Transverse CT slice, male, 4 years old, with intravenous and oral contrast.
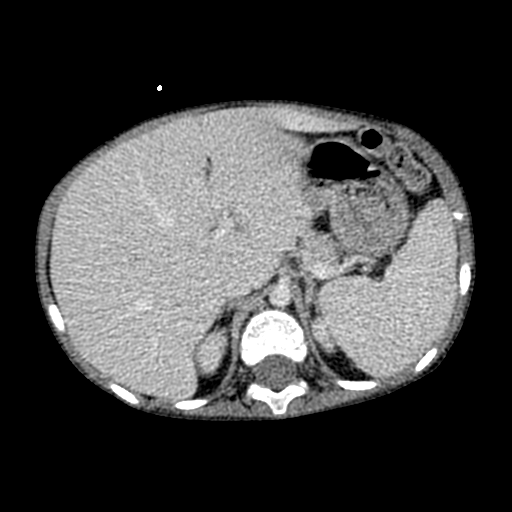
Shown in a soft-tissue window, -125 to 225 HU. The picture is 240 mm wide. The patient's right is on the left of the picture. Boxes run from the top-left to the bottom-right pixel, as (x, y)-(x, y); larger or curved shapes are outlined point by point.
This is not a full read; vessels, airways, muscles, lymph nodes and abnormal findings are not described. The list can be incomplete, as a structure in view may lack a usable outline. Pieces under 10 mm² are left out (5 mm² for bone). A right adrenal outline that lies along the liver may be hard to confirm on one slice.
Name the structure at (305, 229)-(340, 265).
Pancreas.
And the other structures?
Liver: outline (244, 107) (294, 109) (360, 125) (352, 131) (327, 134) (287, 130) (300, 141) (299, 193) (312, 212) (304, 234) (259, 288) (246, 294) (228, 294) (223, 298) (217, 318) (193, 353) (197, 389) (190, 398) (172, 399) (132, 390) (89, 364) (70, 342) (50, 278) (52, 236) (58, 204) (66, 189) (86, 168) (118, 146) (175, 120)
Right kidney: (194, 326)-(226, 375)
Spinal canal: (255, 355)-(295, 389)
Stomach: outline (321, 137) (338, 137) (355, 145) (378, 163) (400, 187) (406, 203) (406, 227) (401, 243) (393, 251) (374, 254) (344, 246) (334, 229) (330, 210) (327, 207) (314, 208) (304, 198) (302, 154) (311, 142)
Left adrenal gland: (305, 280)-(318, 313)
Left kidney: outline (319, 317) (321, 318) (330, 337) (337, 346) (336, 349) (332, 352) (325, 351) (313, 336) (311, 324) (315, 319)
Spleen: outline (434, 198) (444, 201) (456, 232) (457, 294) (451, 315) (439, 337) (416, 359) (389, 375) (371, 375) (347, 356) (331, 334) (319, 306) (319, 292) (332, 280) (360, 274) (380, 283) (395, 253) (405, 244) (417, 215)
Large intestine: outline (367, 126) (374, 126) (383, 131) (393, 144) (405, 144) (408, 146) (415, 159) (432, 177) (431, 183) (423, 191) (416, 194) (412, 193) (387, 164) (384, 154) (375, 156) (359, 144) (356, 135) (361, 128)
Skeleton: (49, 305)-(63, 329); (111, 384)-(137, 403); (176, 400)-(205, 409); outline (266, 311) (277, 311) (286, 314) (301, 329) (303, 336) (301, 342) (306, 349) (305, 354) (300, 360) (295, 360) (282, 353) (269, 353) (253, 364) (247, 363) (243, 359) (243, 335) (251, 320); outline (301, 382) (305, 384) (303, 389) (304, 392) (300, 395) (293, 397) (286, 404) (285, 410) (282, 413) (275, 413) (268, 403) (263, 400) (256, 399) (248, 392) (250, 387) (255, 384) (261, 388) (267, 388) (277, 394) (288, 386) (298, 386); (338, 381)-(375, 390); (416, 348)-(436, 370); (460, 264)-(469, 293)
Outer skin contour: outline (243, 99) (303, 101) (392, 120) (421, 134) (451, 164) (471, 213) (475, 278) (469, 307) (454, 342) (441, 362) (420, 379) (369, 401) (287, 419) (178, 419) (147, 413) (116, 399) (85, 377) (60, 347) (40, 303) (34, 267) (38, 218) (52, 188) (84, 155) (142, 120) (187, 106)